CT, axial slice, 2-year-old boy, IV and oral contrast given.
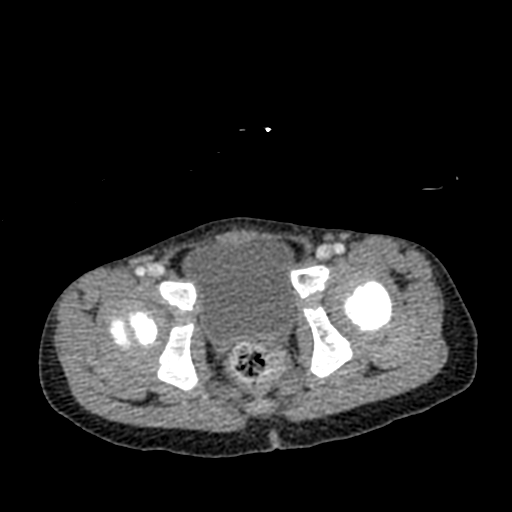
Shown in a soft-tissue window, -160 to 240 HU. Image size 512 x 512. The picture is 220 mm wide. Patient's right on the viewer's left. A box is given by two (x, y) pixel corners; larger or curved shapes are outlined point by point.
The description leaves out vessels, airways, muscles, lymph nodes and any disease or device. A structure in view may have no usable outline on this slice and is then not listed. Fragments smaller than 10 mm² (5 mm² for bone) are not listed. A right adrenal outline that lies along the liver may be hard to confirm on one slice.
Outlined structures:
[{"structure": "right femoral head", "location": ["(110, 318)-(131, 349)", "(127, 310)-(157, 347)"]},
{"structure": "urinary bladder", "location": ["outline (269, 241) (286, 245) (292, 254) (288, 271) (293, 310) (291, 325) (284, 335) (244, 337) (219, 348) (202, 325) (199, 289) (186, 273) (186, 259) (202, 248) (238, 248)"]},
{"structure": "rectum", "location": ["(226, 340)-(283, 394)"]},
{"structure": "left femoral head", "location": ["(344, 279)-(391, 330)"]},
{"structure": "other bones", "location": ["(158, 324)-(197, 390)", "(160, 282)-(196, 310)", "(291, 266)-(328, 298)", "outline (319, 307) (324, 311) (329, 323) (349, 343) (352, 352) (351, 357) (348, 360) (323, 377) (318, 376) (311, 370) (314, 338) (311, 326) (304, 313) (304, 309) (315, 310)"]},
{"structure": "skin surface", "location": ["outline (231, 217) (386, 234) (425, 248) (448, 272) (475, 328) (477, 357) (469, 383) (456, 395) (429, 409) (353, 437) (310, 447) (230, 457) (198, 457) (117, 445) (85, 431) (60, 414) (47, 399) (40, 382) (39, 347) (47, 316) (61, 293) (77, 278) (98, 266) (201, 224)"]}]